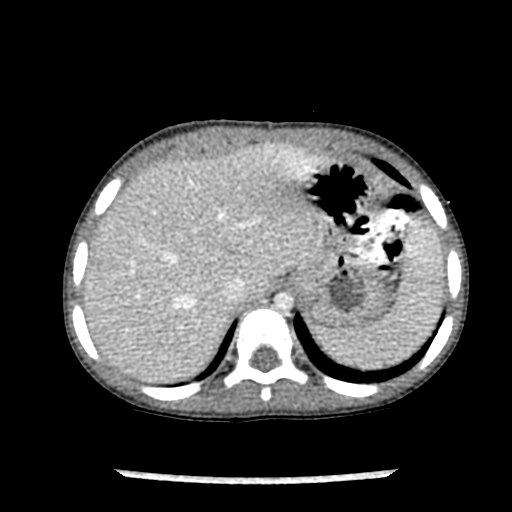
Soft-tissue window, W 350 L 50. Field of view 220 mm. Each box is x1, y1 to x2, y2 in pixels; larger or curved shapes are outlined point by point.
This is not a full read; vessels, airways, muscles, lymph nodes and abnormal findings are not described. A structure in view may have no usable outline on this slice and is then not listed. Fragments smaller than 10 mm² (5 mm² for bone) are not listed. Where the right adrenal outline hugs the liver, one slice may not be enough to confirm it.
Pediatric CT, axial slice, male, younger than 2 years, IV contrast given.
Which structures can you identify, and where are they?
[{"structure": "liver", "location": ["outline [270, 141, 294, 146, 323, 158, 292, 185, 293, 198, 312, 236, 307, 262, 299, 269, 287, 269, 274, 284, 251, 297, 235, 313, 210, 360, 195, 375, 176, 382, 150, 382, 124, 373, 96, 347, 82, 300, 90, 246, 110, 206, 134, 176, 149, 164, 163, 160, 212, 159]"], "area": "70.8 cm²"},
{"structure": "spinal canal", "location": ["x1=255 y1=348 x2=275 y2=370"]},
{"structure": "stomach", "location": ["outline [335, 159, 351, 160, 375, 173, 380, 181, 379, 191, 352, 219, 340, 243, 342, 250, 382, 281, 389, 292, 385, 311, 364, 324, 330, 325, 317, 320, 289, 277, 293, 271, 306, 267, 315, 244, 306, 215, 296, 198, 295, 187, 317, 168]"], "area": "18.8 cm²"},
{"structure": "left lung", "location": ["outline [297, 318, 303, 323, 312, 343, 320, 355, 327, 360, 328, 365, 326, 367, 320, 366, 320, 362, 315, 361, 312, 358, 298, 336, 295, 326]", "x1=383 y1=167 x2=398 y2=178"], "area": "1.1 cm²"},
{"structure": "spleen", "location": ["outline [417, 216, 425, 218, 433, 227, 443, 256, 443, 291, 433, 328, 416, 349, 390, 365, 366, 368, 338, 361, 317, 341, 310, 323, 323, 328, 343, 328, 369, 326, 381, 321, 396, 301, 408, 223]"], "area": "15.3 cm²"},
{"structure": "large intestine", "location": ["outline [386, 187, 399, 187, 412, 192, 421, 199, 425, 207, 425, 213, 417, 213, 406, 222, 393, 301, 386, 282, 346, 252, 342, 246, 342, 240, 351, 223]"], "area": "8.7 cm²"},
{"structure": "bones", "location": ["outline [76, 306, 78, 306, 83, 313, 90, 339, 97, 354, 96, 358, 92, 357, 84, 349, 76, 333, 72, 316]", "x1=73 y1=242 x2=87 y2=284", "x1=95 y1=179 x2=120 y2=214", "x1=143 y1=384 x2=198 y2=400", "outline [258, 309, 271, 309, 283, 318, 292, 342, 290, 360, 293, 366, 306, 376, 303, 383, 288, 377, 278, 378, 270, 383, 261, 383, 245, 378, 230, 386, 224, 381, 235, 370, 238, 363, 237, 340, 240, 325, 249, 313] with a hole [260, 343, 270, 344, 278, 352, 282, 359, 282, 364, 279, 367, 263, 373, 248, 365, 247, 361, 251, 352]", "x1=263 y1=388 x2=272 y2=400", "outline [326, 377, 352, 384, 374, 386, 376, 390, 369, 395, 361, 397, 348, 396, 341, 394, 330, 388, 325, 381]", "x1=420 y1=186 x2=446 y2=227", "outline [447, 317, 450, 317, 452, 319, 451, 331, 447, 340, 437, 355, 427, 365, 422, 368, 420, 367, 434, 338]", "x1=447 y1=251 x2=461 y2=297"]},
{"structure": "skin surface", "location": ["outline [204, 119, 315, 121, 354, 126, 387, 139, 429, 176, 444, 196, 459, 226, 468, 261, 469, 289, 459, 338, 445, 361, 422, 384, 381, 409, 356, 415, 214, 422, 147, 413, 113, 395, 87, 372, 68, 339, 62, 307, 64, 263, 80, 213, 104, 174, 134, 144, 168, 126]"]}]